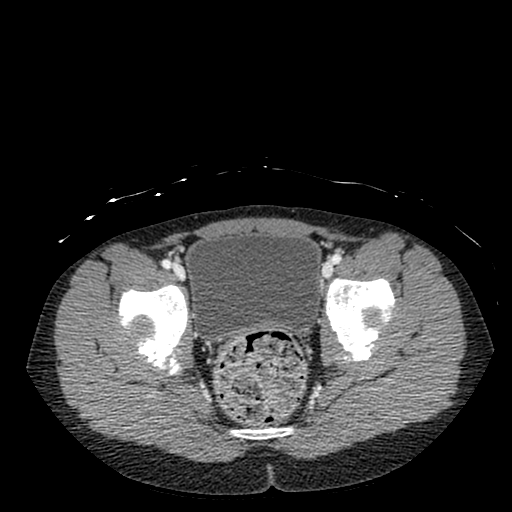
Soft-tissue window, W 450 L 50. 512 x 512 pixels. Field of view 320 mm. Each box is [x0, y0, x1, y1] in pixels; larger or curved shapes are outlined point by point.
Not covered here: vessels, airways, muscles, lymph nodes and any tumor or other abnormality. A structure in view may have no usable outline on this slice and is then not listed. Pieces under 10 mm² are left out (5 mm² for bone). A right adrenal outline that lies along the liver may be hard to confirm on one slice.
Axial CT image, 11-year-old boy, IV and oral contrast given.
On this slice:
Urinary bladder at outline 249,233 300,237 315,245 319,257 315,323 305,334 268,324 242,329 217,342 207,341 197,330 188,252 200,240. Rectum at outline 269,327 287,331 303,352 307,368 303,397 297,410 278,423 244,425 229,417 216,397 213,381 216,360 231,338. Bones at outline 170,285 179,289 187,309 185,328 170,356 179,366 174,373 170,372 169,357 165,360 164,367 160,368 138,351 139,344 153,335 153,322 142,313 134,317 127,325 123,325 119,312 120,301 125,292 129,290 150,292; outline 266,428 291,428 292,431 286,435 277,435 262,439 240,437 232,433 233,430 261,430; outline 379,278 388,283 394,298 390,316 384,321 379,308 368,307 363,310 363,323 368,328 374,328 377,331 377,337 372,342 370,355 366,359 355,360 338,340 330,324 326,313 328,289 336,279 366,282. The skin surface is at outline 253,204 313,208 391,224 441,252 467,282 491,339 487,363 475,386 447,424 417,453 388,473 356,485 322,491 264,491 226,496 155,487 120,472 82,443 55,413 32,379 28,356 42,308 56,281 75,262 111,238 144,226 197,212.